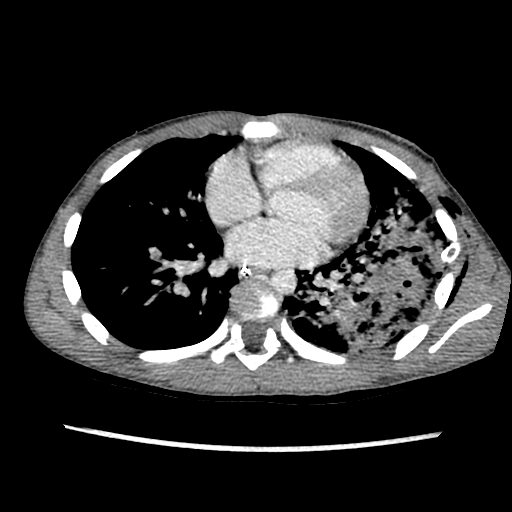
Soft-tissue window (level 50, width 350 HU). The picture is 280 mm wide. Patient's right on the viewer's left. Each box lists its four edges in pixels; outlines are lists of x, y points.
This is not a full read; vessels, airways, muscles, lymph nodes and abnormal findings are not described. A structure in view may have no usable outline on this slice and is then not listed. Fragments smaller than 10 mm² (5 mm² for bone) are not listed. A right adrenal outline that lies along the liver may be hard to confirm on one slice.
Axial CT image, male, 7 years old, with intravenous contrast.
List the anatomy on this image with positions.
| Structure | Location |
|---|---|
| Right lung | outline (210, 134) (240, 138) (208, 166) (203, 192) (195, 195) (190, 190) (187, 193) (190, 200) (204, 204) (223, 243) (221, 253) (208, 262) (201, 252) (194, 259) (166, 259) (156, 246) (147, 250) (148, 257) (159, 264) (154, 270) (156, 272) (170, 268) (174, 271) (175, 278) (163, 289) (185, 298) (190, 294) (183, 279) (185, 276) (204, 269) (211, 278) (219, 278) (229, 270) (236, 270) (237, 282) (229, 289) (227, 310) (215, 330) (196, 343) (169, 349) (132, 347) (113, 336) (89, 310) (82, 297) (71, 260) (72, 245) (82, 214) (95, 193) (148, 148) (170, 138) (193, 139) |
| Heart | outline (277, 137) (312, 137) (337, 146) (352, 159) (365, 183) (368, 214) (361, 233) (342, 252) (321, 263) (290, 268) (269, 268) (252, 263) (225, 244) (208, 214) (206, 182) (216, 161) (242, 144) |
| Esophagus | left=237, top=266, right=256, bottom=279 |
| Spinal canal | left=243, top=325, right=265, bottom=346 |
| Left lung | outline (336, 140) (373, 152) (414, 181) (431, 202) (435, 219) (446, 238) (446, 243) (437, 246) (432, 254) (433, 262) (441, 272) (432, 286) (407, 258) (401, 256) (384, 263) (370, 264) (364, 271) (353, 274) (347, 284) (337, 271) (328, 277) (319, 275) (315, 279) (323, 289) (320, 302) (348, 340) (349, 346) (344, 353) (330, 351) (303, 339) (281, 310) (282, 300) (296, 286) (296, 270) (312, 270) (326, 262) (355, 238) (366, 221) (368, 192) (363, 176) (336, 146); left=355, top=293, right=365, bottom=300; left=391, top=330, right=402, bottom=341; left=394, top=306, right=419, bottom=324 |
| Bones | left=62, top=271, right=80, bottom=303; left=64, top=214, right=80, bottom=245; outline (86, 313) (93, 316) (107, 331) (105, 343) (101, 343) (98, 341) (84, 325) (82, 316); outline (136, 150) (139, 150) (138, 154) (115, 175) (105, 181) (101, 180) (105, 171) (112, 164) (130, 152); outline (224, 320) (228, 322) (225, 336) (219, 342) (204, 351) (194, 352) (187, 357) (178, 359) (173, 362) (150, 362) (146, 361) (140, 356) (147, 351) (172, 350) (197, 344) (211, 336) (219, 328); outline (235, 324) (238, 325) (241, 329) (240, 336) (243, 343) (243, 347) (238, 351) (244, 355) (261, 355) (268, 351) (264, 346) (264, 341) (266, 338) (267, 331) (269, 329) (271, 329) (275, 333) (276, 339) (279, 342) (279, 345) (275, 352) (254, 370) (250, 369) (244, 364) (234, 351) (228, 352) (223, 357) (223, 360) (219, 363) (214, 361) (211, 357) (214, 351) (216, 351) (231, 339) (231, 328); left=242, top=121, right=277, bottom=137; left=260, top=297, right=277, bottom=316; outline (283, 319) (285, 319) (289, 328) (304, 341) (324, 351) (340, 356) (343, 359) (343, 361) (339, 364) (331, 364) (319, 362) (300, 355) (282, 334) (281, 323); outline (373, 148) (382, 149) (395, 156) (409, 167) (415, 174) (415, 177) (408, 177) (403, 174) (377, 154) (373, 150); outline (420, 325) (425, 325) (428, 328) (424, 337) (413, 349) (403, 357) (396, 359) (395, 355) (397, 345) (400, 340); outline (486, 303) (490, 304) (491, 308) (485, 315) (478, 319) (466, 322) (457, 328) (435, 351) (429, 351) (430, 347) (435, 344) (450, 327) (462, 316) (481, 307); left=435, top=274, right=453, bottom=307; outline (438, 210) (444, 211) (452, 221) (456, 229) (456, 239) (450, 239) (443, 231) (436, 217) (436, 212) |
| Skin surface | outline (216, 110) (252, 114) (293, 112) (352, 120) (399, 134) (423, 149) (436, 162) (460, 200) (510, 264) (510, 300) (489, 353) (448, 373) (380, 389) (324, 397) (214, 397) (170, 391) (113, 377) (78, 365) (47, 348) (26, 321) (24, 290) (34, 254) (62, 201) (91, 163) (116, 142) (166, 120) |